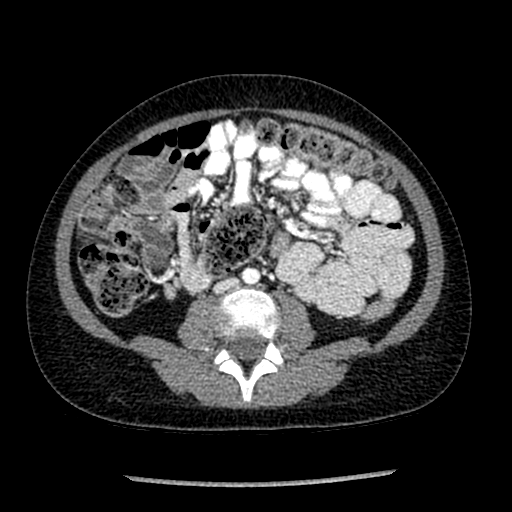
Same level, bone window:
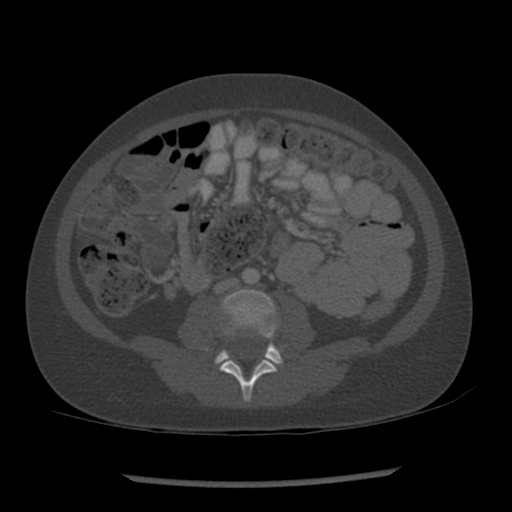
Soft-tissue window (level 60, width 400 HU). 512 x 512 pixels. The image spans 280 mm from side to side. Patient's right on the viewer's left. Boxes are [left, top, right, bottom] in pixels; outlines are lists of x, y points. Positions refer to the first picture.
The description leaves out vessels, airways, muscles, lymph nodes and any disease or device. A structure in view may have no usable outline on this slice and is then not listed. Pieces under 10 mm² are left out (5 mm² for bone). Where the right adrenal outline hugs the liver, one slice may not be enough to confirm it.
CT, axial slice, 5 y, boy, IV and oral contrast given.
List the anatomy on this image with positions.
- Large bowel: outline 114,173 127,177 141,195 140,202 124,213 121,220 135,232 136,250 150,282 149,292 132,310 120,317 108,316 97,307 77,259 77,221 82,205 97,184; outline 242,204 257,205 270,215 271,226 263,247 250,262 233,273 226,275 206,273 200,254 206,234 223,213; outline 267,118 286,124 312,126 369,150 377,159 385,162 389,173 394,177 393,185 387,188 364,175 315,168 309,160 283,151 274,144 262,143 254,134 241,131 246,119 255,122; [269, 232, 289, 258]; [360, 301, 397, 322]; area 49.1 cm²
- Small bowel: outline 203,119 231,120 242,134 250,135 260,145 275,147 321,172 348,176 355,183 367,180 396,199 401,209 400,219 414,232 413,242 406,252 411,262 411,273 404,293 397,299 371,295 365,299 359,312 347,318 331,315 299,297 275,273 280,256 293,241 303,239 318,244 328,259 338,260 343,256 338,234 309,224 297,212 301,201 299,197 273,188 265,181 258,181 255,175 250,179 252,199 246,202 233,200 235,170 232,166 209,178 214,185 214,193 205,204 197,195 190,201 191,215 195,219 204,216 209,221 204,236 193,240 192,250 201,270 211,279 210,287 193,296 182,283 173,253 162,266 152,266 144,257 140,234 127,220 128,214 141,204 142,191 136,181 116,169 115,164 138,142; area 85.1 cm²
- Bone: outline 270,344 272,344 280,353 282,362 280,364 274,365 277,369 276,371 264,373 255,381 249,400 245,400 239,382 231,374 222,371 219,368 221,363 216,363 215,359 219,353 225,351 229,356 228,358 239,366 242,371 243,377 248,380 251,377 254,368 265,358 264,354 266,348; [217, 289, 275, 337]
- Body surface (skin): outline 221,74 284,74 334,88 386,123 434,179 449,206 463,244 471,291 471,323 466,351 455,377 430,404 400,418 343,429 178,433 122,427 98,419 65,401 44,377 28,333 26,286 36,235 56,189 87,147 127,111 177,84